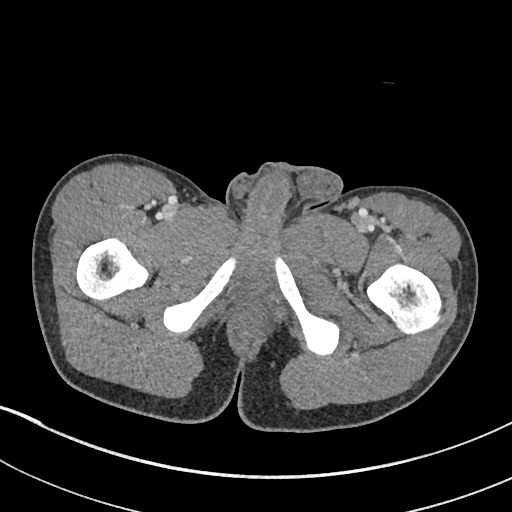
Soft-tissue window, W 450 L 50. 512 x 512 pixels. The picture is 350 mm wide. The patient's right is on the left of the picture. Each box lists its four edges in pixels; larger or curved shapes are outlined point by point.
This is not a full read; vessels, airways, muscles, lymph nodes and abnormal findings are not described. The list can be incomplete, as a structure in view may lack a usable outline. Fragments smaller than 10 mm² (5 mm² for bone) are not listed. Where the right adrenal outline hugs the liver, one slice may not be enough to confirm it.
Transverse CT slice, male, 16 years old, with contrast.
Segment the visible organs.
[{"structure": "gonads (testes)", "location": ["outline (242, 179) (250, 180) (251, 186) (246, 194) (241, 197) (236, 197) (232, 192) (232, 187) (238, 180)", "outline (305, 169) (324, 169) (336, 174) (342, 181) (342, 187) (340, 191) (334, 197) (322, 201) (316, 201) (302, 197) (297, 191) (295, 179) (298, 173)"]},
{"structure": "right proximal femur", "location": ["outline (108, 238) (116, 238) (121, 241) (147, 271) (147, 277) (140, 287) (127, 289) (106, 299) (95, 299) (86, 295) (79, 287) (76, 280) (77, 264) (82, 252) (88, 246)"]},
{"structure": "left proximal femur", "location": ["outline (399, 263) (425, 274) (432, 281) (441, 298) (439, 319) (428, 329) (411, 335) (401, 331) (391, 317) (372, 302) (366, 293) (367, 287) (387, 268)"]},
{"structure": "other bones", "location": ["outline (229, 259) (233, 259) (234, 265) (226, 283) (219, 293) (201, 311) (191, 326) (184, 331) (172, 331) (167, 328) (164, 324) (165, 310) (171, 306) (193, 299) (208, 284) (218, 269)", "outline (278, 258) (288, 267) (307, 311) (318, 318) (331, 322) (337, 327) (337, 345) (330, 353) (321, 355) (312, 351) (307, 346) (300, 321) (282, 292) (278, 282) (276, 272) (276, 260)"]},
{"structure": "skin surface", "location": ["outline (106, 154) (145, 158) (174, 170) (216, 198) (237, 176) (274, 162) (323, 168) (334, 173) (350, 188) (406, 186) (438, 196) (465, 224) (477, 261) (475, 311) (461, 347) (437, 380) (405, 407) (365, 425) (313, 433) (256, 429) (248, 425) (233, 407) (206, 421) (165, 421) (113, 407) (78, 391) (54, 367) (42, 335) (32, 289) (32, 244) (38, 217) (56, 183) (78, 164)"]}]